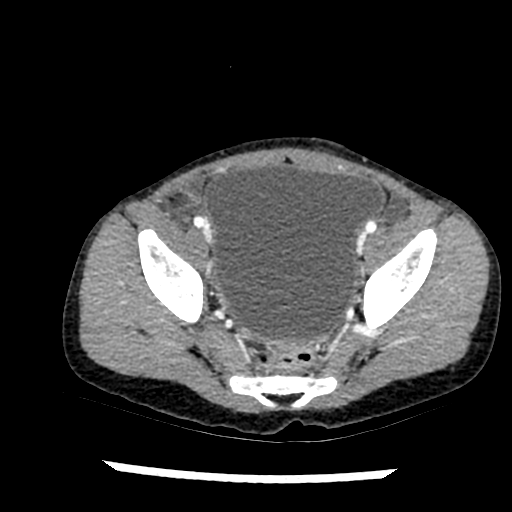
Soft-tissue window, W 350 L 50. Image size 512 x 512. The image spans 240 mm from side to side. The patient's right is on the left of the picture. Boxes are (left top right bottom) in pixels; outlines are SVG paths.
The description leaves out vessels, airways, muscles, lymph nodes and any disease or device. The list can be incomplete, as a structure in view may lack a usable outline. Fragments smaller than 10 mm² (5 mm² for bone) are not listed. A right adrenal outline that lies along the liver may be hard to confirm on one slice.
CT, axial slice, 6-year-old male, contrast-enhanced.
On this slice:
[{"structure": "large intestine", "location": ["outline M299 345H306L315 349L318 355V362L314 367L310 369L302 368L299 365L296 358L289 351L278 347Z"]},
{"structure": "urinary bladder", "location": ["outline M270 163L339 174H362L375 181L386 196L383 209L357 235L353 301L338 332L322 347L309 343L268 344L245 335L225 310L212 281L213 236L202 202L204 187L213 176L227 168Z"]},
{"structure": "rectum", "location": ["(253 348 298 374)"]},
{"structure": "bones", "location": ["outline M145 229L153 230L171 251L198 273L202 281V308L199 317L194 322H187L179 318L149 288L141 266L138 244V235Z", "outline M233 376H242L245 378L294 376L311 378L314 380L332 377L336 381V386L330 392L317 395L298 407H295L293 404L304 394L303 391L285 394L262 392L261 395L273 404L268 406L253 396L233 391L230 385V379Z", "outline M426 229L433 230L436 244L430 268L423 283L386 322L377 327L368 326L363 311L366 282L377 269Z"]},
{"structure": "skin surface", "location": ["outline M291 136L318 137L342 144L447 198L478 224L497 258L501 296L495 339L477 374L450 393L391 415L336 429L298 425L268 435L209 427L170 417L113 396L83 380L65 354L63 310L79 252L100 218L125 197L205 154L241 142Z"]}]